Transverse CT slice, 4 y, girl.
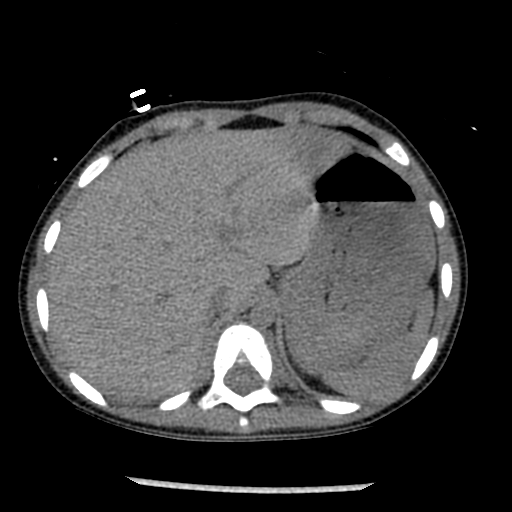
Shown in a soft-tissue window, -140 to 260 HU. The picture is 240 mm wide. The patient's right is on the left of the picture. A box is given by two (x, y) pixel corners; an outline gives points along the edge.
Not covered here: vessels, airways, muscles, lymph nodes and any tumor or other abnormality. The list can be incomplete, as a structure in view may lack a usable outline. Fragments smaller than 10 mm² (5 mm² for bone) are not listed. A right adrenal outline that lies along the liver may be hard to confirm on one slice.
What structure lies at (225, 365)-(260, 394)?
Spinal canal.
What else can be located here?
- Liver: outline (283, 125) (320, 128) (354, 144) (311, 181) (310, 189) (319, 210) (302, 254) (295, 262) (278, 266) (255, 301) (214, 318) (207, 333) (199, 373) (185, 390) (148, 405) (129, 404) (100, 393) (71, 365) (55, 337) (49, 318) (46, 292) (48, 265) (64, 218) (73, 204) (93, 181) (125, 154) (147, 142) (194, 131) (252, 130)
- Spleen: outline (428, 288) (433, 295) (433, 315) (429, 332) (413, 368) (395, 389) (377, 396) (358, 397) (345, 394) (324, 382) (322, 378) (324, 374) (357, 366) (407, 333) (420, 298)
- Stomach: outline (362, 148) (372, 148) (394, 162) (419, 191) (433, 223) (434, 268) (402, 333) (353, 365) (319, 372) (312, 367) (285, 325) (276, 283) (282, 274) (302, 261) (320, 216) (321, 205) (313, 188) (314, 180) (329, 166)
- Pancreas: (287, 336)-(310, 372)
- Skeleton: (36, 289)-(48, 329); (44, 221)-(60, 252); outline (71, 373) (78, 375) (95, 389) (101, 395) (104, 404) (103, 405) (96, 403) (81, 393) (72, 383) (69, 376); (78, 156)-(108, 186); (160, 392)-(189, 410); outline (240, 324) (253, 328) (263, 338) (270, 355) (271, 372) (267, 380) (263, 378) (240, 350) (222, 381) (227, 388) (242, 397) (266, 387) (276, 399) (258, 403) (245, 411) (236, 409) (224, 401) (205, 409) (200, 403) (212, 386) (218, 342) (226, 329); (240, 419)-(246, 424); (321, 400)-(358, 414); (386, 143)-(408, 164); outline (432, 338) (437, 339) (436, 351) (427, 367) (420, 375) (414, 379) (412, 378) (412, 375) (416, 364) (428, 342); (429, 201)-(444, 227); (441, 264)-(452, 296)
- Outer skin contour: outline (292, 92) (329, 92) (374, 110) (415, 147) (447, 195) (465, 245) (467, 293) (457, 334) (439, 372) (418, 395) (372, 425) (348, 433) (309, 439) (172, 439) (113, 425) (69, 403) (50, 384) (34, 360) (18, 309) (18, 278) (24, 251) (38, 217) (58, 185) (112, 125) (158, 104) (184, 100) (233, 101)